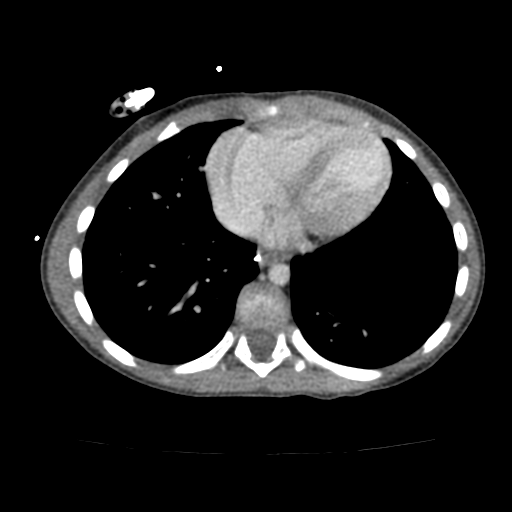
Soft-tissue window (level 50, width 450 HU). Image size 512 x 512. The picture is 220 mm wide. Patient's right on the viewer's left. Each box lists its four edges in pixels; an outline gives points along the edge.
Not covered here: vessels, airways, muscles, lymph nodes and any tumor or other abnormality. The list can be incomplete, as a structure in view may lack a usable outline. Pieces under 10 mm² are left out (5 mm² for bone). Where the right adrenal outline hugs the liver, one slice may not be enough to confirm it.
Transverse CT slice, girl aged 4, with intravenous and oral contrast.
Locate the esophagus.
At left=253, top=250, right=291, bottom=268.
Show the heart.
Outline (282, 119) (324, 120) (367, 130) (379, 138) (390, 163) (389, 183) (373, 210) (348, 231) (304, 251) (248, 239) (224, 226) (215, 216) (206, 175) (210, 150) (225, 132) (245, 124).
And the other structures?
- Right lung: outline (224, 120) (233, 124) (218, 133) (196, 169) (203, 176) (215, 221) (230, 234) (254, 246) (251, 260) (257, 266) (257, 272) (239, 288) (231, 320) (210, 349) (177, 363) (141, 357) (116, 342) (90, 306) (82, 258) (88, 229) (114, 183) (139, 158) (191, 126) with a hole (147, 189) (156, 189) (164, 198) (152, 200) with a hole (195, 277) (209, 277) (211, 281) (203, 283) (184, 306) (189, 323) (186, 326) (178, 312) (166, 319) (165, 313)
- Spinal canal: outline (254, 330) (264, 331) (272, 336) (273, 346) (269, 354) (258, 355) (250, 350) (248, 345) (248, 335)
- Left lung: outline (385, 140) (392, 141) (427, 178) (451, 224) (458, 251) (458, 269) (449, 312) (424, 343) (397, 363) (368, 369) (336, 363) (317, 353) (292, 321) (286, 288) (289, 262) (294, 255) (345, 233) (378, 203) (391, 173)
- Bones: left=69, top=248, right=81, bottom=278; left=74, top=291, right=92, bottom=323; left=77, top=206, right=93, bottom=232; left=103, top=340, right=134, bottom=365; left=108, top=159, right=127, bottom=181; left=158, top=122, right=178, bottom=140; outline (227, 332) (231, 333) (233, 340) (230, 346) (212, 367) (190, 373) (177, 373) (175, 371) (177, 367) (191, 362) (208, 353) (224, 338); outline (280, 334) (283, 334) (285, 344) (290, 354) (263, 377) (259, 376) (254, 370) (247, 366) (235, 354) (238, 342) (240, 338) (244, 336) (251, 354) (250, 359) (254, 363) (269, 363) (273, 360) (272, 353) (274, 351) (278, 336); outline (295, 330) (298, 330) (305, 342) (319, 356) (325, 360) (342, 366) (376, 371) (379, 372) (379, 376) (374, 379) (365, 381) (352, 380) (338, 375) (317, 363) (309, 361) (298, 350) (292, 341) (292, 334); left=297, top=363, right=303, bottom=369; left=396, top=139, right=415, bottom=158; left=424, top=322, right=450, bottom=352; left=433, top=182, right=449, bottom=206; left=453, top=222, right=467, bottom=249; left=456, top=266, right=468, bottom=295
- Skin surface: outline (284, 90) (332, 91) (370, 102) (404, 124) (446, 167) (471, 208) (483, 246) (483, 286) (477, 307) (464, 331) (436, 361) (419, 373) (393, 385) (337, 398) (183, 395) (132, 379) (99, 360) (57, 318) (42, 284) (43, 244) (70, 192) (133, 117) (144, 110) (204, 94)